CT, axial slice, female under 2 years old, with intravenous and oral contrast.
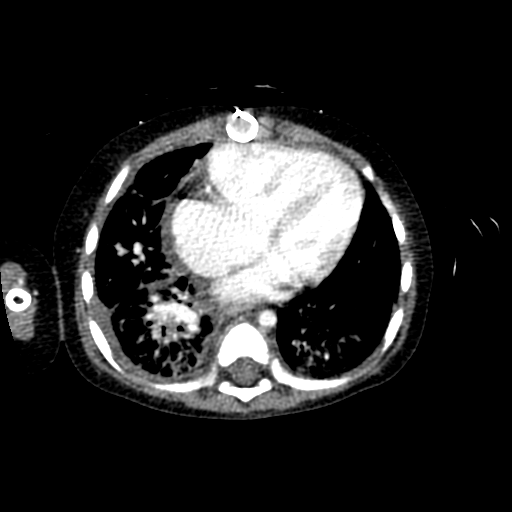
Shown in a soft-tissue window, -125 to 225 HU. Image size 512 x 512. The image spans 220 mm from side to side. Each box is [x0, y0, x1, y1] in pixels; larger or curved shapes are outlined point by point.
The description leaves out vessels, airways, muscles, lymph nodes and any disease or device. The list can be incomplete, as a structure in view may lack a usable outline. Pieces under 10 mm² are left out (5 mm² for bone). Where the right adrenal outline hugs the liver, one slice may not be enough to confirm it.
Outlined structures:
Right lung: outline 201,142 209,144 209,150 192,172 187,194 170,208 164,227 167,254 177,272 189,280 194,291 160,301 153,307 151,317 173,338 197,330 205,316 209,318 212,329 193,366 184,372 162,377 135,366 121,351 95,292 93,258 104,218 134,172 162,152. Heart: outline 242,142 292,144 337,155 353,168 363,189 355,230 337,262 318,283 303,287 278,304 230,301 218,305 208,294 204,280 179,260 171,242 170,220 174,207 201,183 202,165 208,152 219,144. Esophagus: [223, 303, 259, 317]. The spinal canal is at [230, 357, 259, 385]. The left lung is at outline 368,185 374,189 390,218 400,258 397,297 381,339 365,358 350,366 337,365 325,350 306,340 294,340 291,349 282,352 276,339 278,311 296,296 316,287 337,265 356,231. The bones are at [5, 288, 31, 311]; [82, 272, 92, 301]; [86, 226, 97, 253]; outline 90,321 95,322 100,329 109,346 111,357 119,369 117,369 109,362 98,347 91,333 89,323; [106, 168, 127, 202]; [156, 381, 202, 391]; [218, 323, 268, 365]; outline 263,379 266,379 269,382 269,389 253,396 246,401 242,400 235,395 224,393 219,389 220,385 224,382 227,382 230,386 237,388 254,388 258,386; outline 274,360 277,360 283,372 294,378 318,381 342,379 345,380 342,383 327,388 309,390 299,389 288,383 281,382 275,377 272,370 272,363; [384, 309, 402, 348]; [393, 214, 404, 242]; [401, 262, 411, 291]. The skin surface is at outline 202,104 294,104 314,108 360,128 395,161 427,225 433,256 433,284 420,339 407,362 392,377 317,409 260,419 208,419 158,411 108,393 63,360 38,368 25,361 1,305 4,301 0,282 1,239 44,245 51,238 64,203 80,174 107,141 155,114.